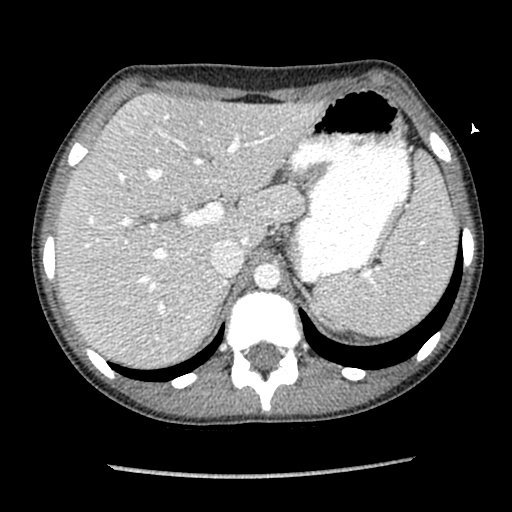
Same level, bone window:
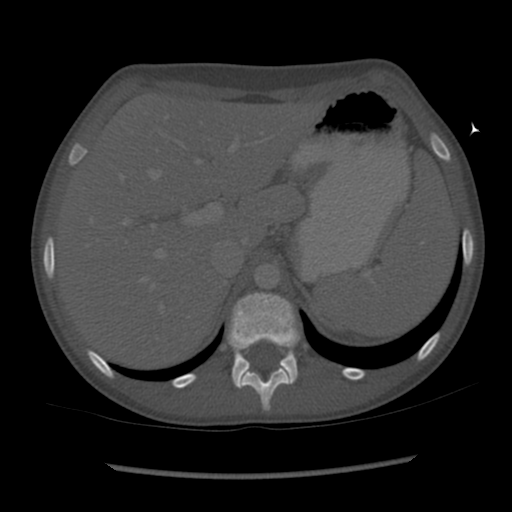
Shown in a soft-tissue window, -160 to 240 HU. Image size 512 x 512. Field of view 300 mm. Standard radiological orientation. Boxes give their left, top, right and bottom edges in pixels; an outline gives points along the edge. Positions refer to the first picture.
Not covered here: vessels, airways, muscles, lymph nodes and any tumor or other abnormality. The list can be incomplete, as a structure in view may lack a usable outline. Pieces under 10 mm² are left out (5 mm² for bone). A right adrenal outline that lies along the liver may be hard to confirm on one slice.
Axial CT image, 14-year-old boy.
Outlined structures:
Liver: outline (147, 93) (246, 104) (287, 104) (325, 97) (317, 114) (267, 183) (268, 186) (288, 184) (298, 190) (303, 197) (300, 210) (292, 218) (269, 227) (265, 238) (247, 251) (242, 268) (226, 286) (209, 330) (196, 351) (178, 363) (156, 369) (122, 365) (93, 349) (72, 321) (60, 295) (56, 275) (58, 219) (76, 167) (90, 152) (113, 116) (129, 101)
Right lung: outline (217, 336) (220, 336) (220, 341) (213, 352) (202, 363) (186, 373) (183, 373) (165, 381) (148, 381) (146, 379) (136, 379) (124, 375) (116, 369) (117, 366) (127, 368) (130, 370) (161, 370) (164, 368) (170, 368) (194, 357) (206, 348)
Spinal canal: left=248, top=342, right=279, bottom=367
Stomach: outline (364, 85) (389, 93) (401, 108) (412, 175) (411, 190) (367, 264) (349, 272) (330, 273) (307, 283) (296, 274) (288, 246) (305, 213) (308, 198) (300, 185) (282, 175) (281, 169) (327, 103) (344, 90)
Left adrenal gland: outline (291, 276) (303, 287) (320, 308) (330, 317) (323, 314) (322, 315) (337, 332) (326, 327) (311, 312) (307, 305) (304, 295) (293, 283) (290, 277)
Left lung: outline (458, 260) (461, 263) (461, 275) (455, 296) (443, 322) (414, 353) (405, 359) (373, 369) (353, 367) (321, 355) (306, 338) (302, 320) (304, 315) (321, 335) (344, 346) (367, 348) (396, 340) (416, 327) (437, 306) (450, 284)
Spleen: outline (420, 149) (429, 153) (436, 162) (449, 197) (456, 234) (451, 273) (433, 306) (408, 329) (393, 336) (366, 335) (353, 330) (327, 311) (315, 298) (313, 289) (334, 276) (355, 274) (378, 265) (386, 242) (412, 199) (414, 160)
Bones: left=43, top=237, right=55, bottom=278; left=68, top=143, right=87, bottom=165; outline (88, 350) (95, 352) (105, 360) (105, 362) (113, 372) (113, 377) (108, 377) (92, 363) (87, 354); left=172, top=373, right=196, bottom=388; outline (254, 292) (276, 294) (287, 300) (292, 306) (294, 327) (300, 337) (291, 347) (279, 346) (261, 339) (238, 350) (249, 362) (249, 370) (258, 374) (264, 382) (281, 366) (280, 360) (290, 350) (293, 353) (297, 377) (291, 384) (280, 384) (274, 390) (268, 410) (262, 407) (259, 394) (251, 386) (238, 388) (231, 375) (236, 352) (227, 338) (232, 309) (239, 299); left=342, top=368, right=364, bottom=380; left=417, top=333, right=440, bottom=360; outline (432, 133) (435, 133) (448, 149) (450, 153) (450, 158) (448, 160) (439, 157) (432, 149) (430, 143) (430, 136); left=462, top=229, right=473, bottom=265
Skin surface: outline (363, 59) (392, 63) (410, 78) (457, 140) (475, 185) (483, 229) (481, 275) (467, 321) (444, 359) (418, 384) (383, 405) (348, 417) (303, 423) (167, 423) (136, 413) (96, 389) (65, 355) (44, 316) (34, 281) (31, 240) (38, 196) (50, 163) (66, 134) (101, 86) (116, 72) (141, 64) (290, 66)